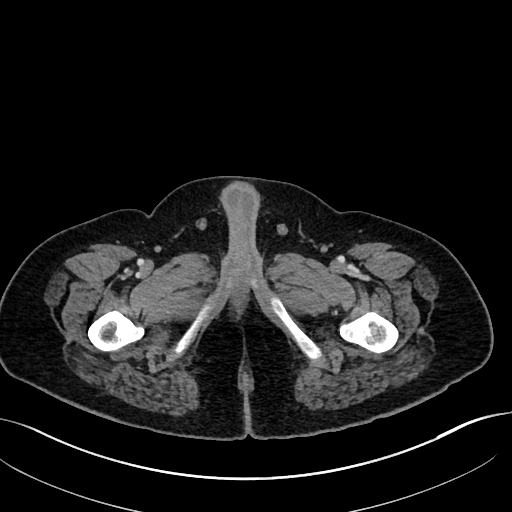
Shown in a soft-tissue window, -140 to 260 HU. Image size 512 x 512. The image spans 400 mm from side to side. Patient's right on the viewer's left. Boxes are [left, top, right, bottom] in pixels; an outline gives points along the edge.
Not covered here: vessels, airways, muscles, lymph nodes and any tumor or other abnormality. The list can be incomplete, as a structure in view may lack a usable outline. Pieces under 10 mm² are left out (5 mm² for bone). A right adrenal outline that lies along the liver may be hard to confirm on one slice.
Pediatric CT, axial slice, 16 y, male, with contrast.
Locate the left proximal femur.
At [340, 312, 397, 352]; 9.3 cm².
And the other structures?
- Right proximal femur: [88, 311, 143, 350]; 8.9 cm²
- Other bones: outline 198,317 201,318 192,330 187,342 180,351 176,351 180,341 191,328; outline 274,300 278,300 281,303 291,320 318,349 319,354 317,357 313,358 307,354 290,329 280,316 274,311 274,304 272,302
- Skin surface: outline 213,176 248,176 294,184 337,210 380,216 436,240 459,261 485,304 493,331 493,344 487,360 438,395 390,417 310,437 244,437 231,441 174,437 114,423 64,403 1,369 1,292 37,246 67,228 110,212 151,210 179,186